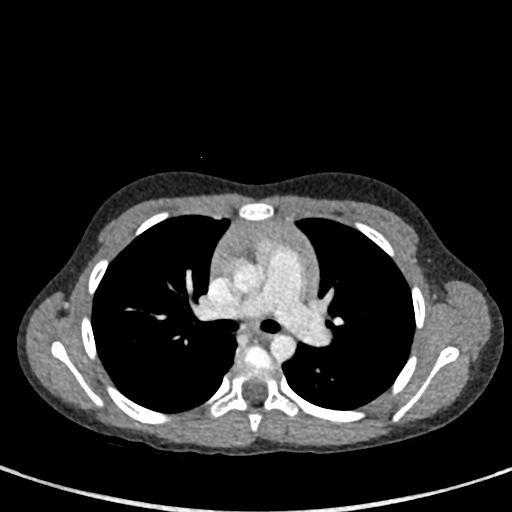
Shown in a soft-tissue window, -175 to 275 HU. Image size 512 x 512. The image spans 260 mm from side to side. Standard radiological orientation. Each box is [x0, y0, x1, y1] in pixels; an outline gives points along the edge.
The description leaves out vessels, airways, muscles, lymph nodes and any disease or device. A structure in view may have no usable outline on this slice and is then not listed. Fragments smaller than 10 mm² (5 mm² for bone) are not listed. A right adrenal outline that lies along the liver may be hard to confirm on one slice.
Transverse CT slice, 6 y, girl, with contrast.
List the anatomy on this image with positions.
| Structure | Location |
|---|---|
| Vertebral canal | [242, 380, 267, 403] |
| Right lung | outline 180,216 204,216 228,222 211,254 207,290 194,298 189,268 185,270 185,290 189,307 197,320 231,320 237,325 231,333 236,345 231,365 210,397 188,409 165,412 137,403 117,387 96,348 92,309 98,286 114,259 148,229 |
| Left lung | outline 313,219 346,226 370,240 395,265 411,297 413,334 403,366 380,393 349,409 323,407 305,399 290,386 284,372 284,366 296,356 300,345 326,348 338,336 333,328 346,324 341,315 332,314 329,310 340,281 335,279 323,290 325,281 318,252 299,226 303,220 |
| Thymus | outline 237,220 255,222 286,220 293,224 309,241 315,254 318,269 316,293 308,295 306,292 305,271 299,253 290,245 270,239 261,239 250,250 236,253 223,270 212,277 211,265 214,251 223,235 |
| Esophagus | [258, 333, 273, 346] |
| Bone | outline 57,341 64,347 69,360 80,374 85,383 101,400 101,405 96,404 81,386 77,378 68,366 51,352 52,344; [81, 318, 95, 358]; [89, 260, 107, 293]; outline 108,388 114,389 130,401 143,408 161,414 166,419 161,423 147,423 133,418 116,404 112,399 108,391; outline 162,213 166,213 167,215 150,221 136,233 138,228 145,221 155,215; [210, 377, 229, 402]; outline 249,372 251,373 251,375 241,383 241,397 245,402 246,407 244,409 232,408 220,415 213,415 211,412 212,406 232,391 233,380 242,375 246,376; [240, 204, 272, 219]; [244, 346, 272, 374]; [249, 414, 260, 430]; outline 266,377 275,381 278,393 286,399 293,407 297,409 294,415 291,416 279,408 267,409 265,407 265,402 268,397 268,383 266,381; outline 282,377 285,379 287,385 294,393 310,404 329,410 351,411 363,415 358,419 351,421 337,422 307,413 282,390; outline 362,225 367,226 380,234 390,245 393,254 391,255 384,250 374,240 373,234 370,233; outline 412,357 415,357 416,360 414,370 407,383 398,392 394,393 393,387 396,379; outline 447,347 454,347 457,349 457,357 453,361 448,362 439,368 429,380 420,396 395,421 394,416 396,413 419,391 430,375 441,351; [412, 287, 424, 327] |
| Body surface (skin) | outline 170,171 197,172 245,183 275,182 321,172 344,172 379,180 401,192 420,210 444,244 482,281 499,310 503,345 497,367 484,390 458,417 426,435 392,447 333,456 290,452 250,456 163,453 96,433 62,415 37,393 22,370 17,351 22,318 34,298 69,258 99,207 112,194 140,178 |